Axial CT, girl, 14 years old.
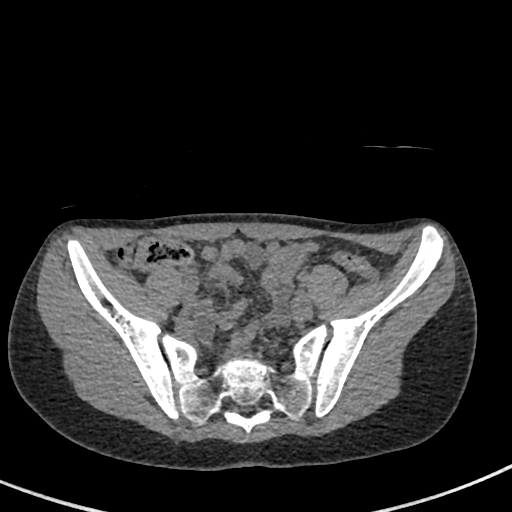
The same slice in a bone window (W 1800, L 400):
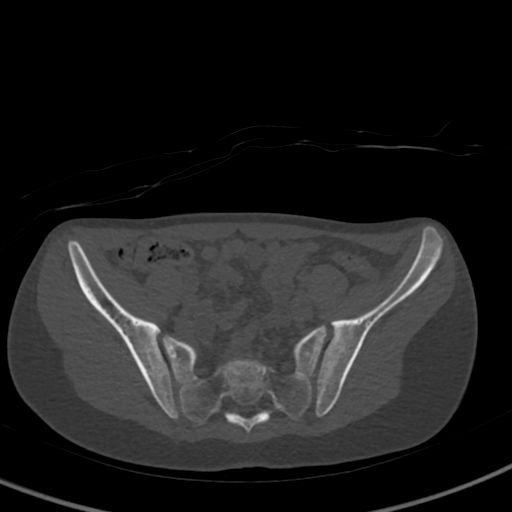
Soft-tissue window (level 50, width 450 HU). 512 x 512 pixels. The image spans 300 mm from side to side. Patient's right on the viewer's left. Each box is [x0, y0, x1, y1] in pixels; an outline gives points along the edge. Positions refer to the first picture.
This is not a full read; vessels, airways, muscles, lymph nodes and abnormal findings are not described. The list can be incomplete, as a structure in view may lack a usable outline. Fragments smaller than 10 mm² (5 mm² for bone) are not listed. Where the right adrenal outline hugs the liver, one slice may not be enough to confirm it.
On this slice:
- Small intestine: outline 205,297 212,298 215,309 218,312 225,309 241,297 246,297 251,300 244,313 230,329 223,330 218,326 215,328 213,341 209,347 203,345 196,339 193,328 194,307 201,298; outline 231,239 240,239 245,244 253,241 262,249 273,240 278,241 282,247 306,240 315,240 319,246 293,279 293,293 288,305 290,325 259,331 248,350 230,349 228,344 233,333 274,307 272,297 260,284 261,273 268,263 265,261 251,269 243,256 233,257 228,264 242,276 243,281 234,289 213,290 205,281 211,262 200,256 203,246 211,245 220,250 222,244
- Large intestine: [111, 235, 194, 273]; outline 340,249 347,250 365,258 379,272 379,275 374,280 367,280 357,273 335,263 330,258 336,251
- Skeleton: outline 70,240 79,243 96,275 121,306 137,317 152,321 160,329 156,341 169,372 176,418 170,417 157,402 121,336 81,290 68,251; outline 322,325 326,335 315,367 308,376 310,399 301,413 290,414 277,408 265,389 249,403 237,403 231,395 224,395 217,410 200,419 194,419 182,410 180,389 183,385 174,376 162,340 166,335 194,349 196,358 192,372 199,380 205,380 234,360 255,361 292,375 296,371 296,344; outline 261,411 268,411 269,418 264,422 253,425 249,431 247,431 240,425 229,422 225,416 225,413 232,412 244,418 250,419; outline 427,226 434,228 442,240 441,253 434,267 411,294 388,310 369,329 335,403 326,413 318,416 317,381 325,352 334,335 331,322 335,319 355,318 381,303 397,287 410,268 418,252 423,230
- Outer skin contour: outline 204,212 291,214 354,224 423,218 441,225 452,237 467,268 477,316 475,354 469,379 457,407 444,425 416,445 366,459 332,465 236,467 206,472 162,469 113,459 69,440 45,422 19,393 8,361 8,329 14,302 22,280 45,239 59,225 77,218 137,219